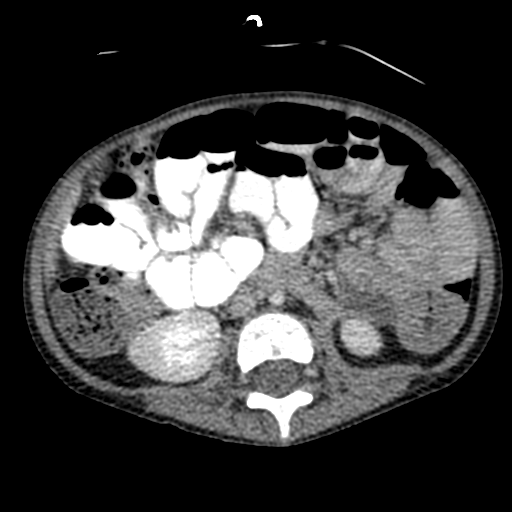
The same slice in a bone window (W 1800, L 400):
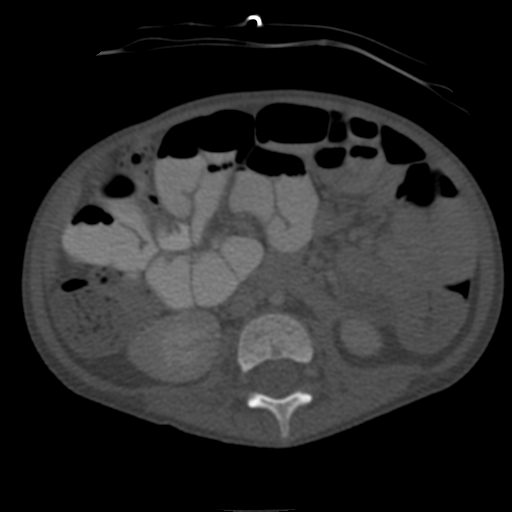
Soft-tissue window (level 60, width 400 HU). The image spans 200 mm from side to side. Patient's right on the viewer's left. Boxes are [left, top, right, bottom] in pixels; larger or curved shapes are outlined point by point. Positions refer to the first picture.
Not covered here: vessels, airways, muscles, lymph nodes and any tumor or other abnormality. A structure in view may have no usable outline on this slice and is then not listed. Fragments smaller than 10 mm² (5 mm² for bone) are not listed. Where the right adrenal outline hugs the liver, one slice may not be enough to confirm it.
Axial CT, female, 3 years old, IV and oral contrast given.
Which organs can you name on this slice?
Liver, gallbladder, small intestine, large intestine, right kidney and left kidney.
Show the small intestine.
Outline 262,101 297,101 334,108 389,126 425,147 456,181 469,209 477,241 477,260 473,271 451,283 410,290 368,291 351,285 339,257 344,249 385,232 397,215 388,210 351,221 296,251 268,249 258,268 222,303 212,308 174,308 140,277 75,265 66,258 60,244 64,226 82,197 105,176 114,172 127,174 138,196 148,194 150,186 145,174 146,164 151,142 160,131 210,110.
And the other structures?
- Liver: outline 74,186 77,186 78,194 59,233 53,275 52,278 49,280 47,278 46,269 44,265 44,254 48,233 58,209
- Gallbladder: [87, 168, 101, 183]
- Large intestine: outline 59,265 138,280 152,290 162,305 162,311 138,326 118,349 98,357 82,357 63,336 51,310 50,299 54,294; outline 146,137 149,139 149,142 144,162 144,174 148,185 148,191 145,196 141,196 135,190 133,176 130,173 122,171 111,160 109,155 113,150 120,146 134,140; outline 468,278 472,280 472,290 461,327 446,345 427,355 407,350 390,327 369,316 363,307 364,301 374,295 434,290
- Right kidney: outline 183,311 209,312 218,320 221,342 213,363 201,376 182,383 165,382 147,375 130,360 128,343 149,324
- Left kidney: [340, 319, 382, 355]
- Bones: outline 266,314 287,315 301,324 311,341 313,350 309,361 296,361 289,357 272,358 265,359 246,371 242,370 237,359 240,335 249,322; outline 298,390 310,394 312,396 312,399 306,404 299,405 292,412 288,420 289,428 285,437 281,436 282,433 279,422 275,415 269,409 263,407 252,408 249,407 247,404 247,400 250,396 256,392 268,395 273,398 283,398
- Skin surface: outline 281,91 348,98 399,116 433,137 475,183 491,213 503,266 499,313 491,336 477,360 458,379 434,393 336,433 285,447 244,445 190,433 115,409 71,389 46,364 34,344 22,297 22,270 28,236 54,183 89,148 131,126 199,100 229,94